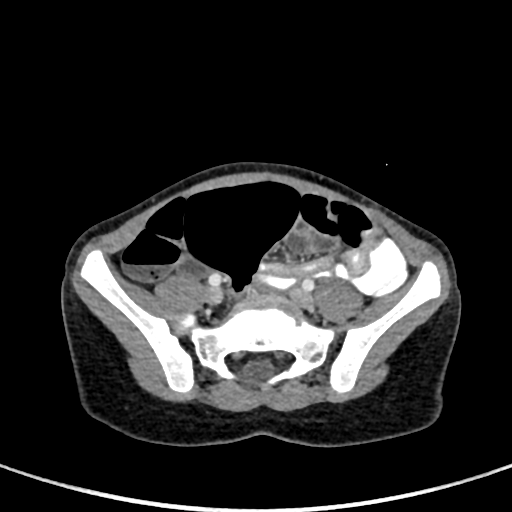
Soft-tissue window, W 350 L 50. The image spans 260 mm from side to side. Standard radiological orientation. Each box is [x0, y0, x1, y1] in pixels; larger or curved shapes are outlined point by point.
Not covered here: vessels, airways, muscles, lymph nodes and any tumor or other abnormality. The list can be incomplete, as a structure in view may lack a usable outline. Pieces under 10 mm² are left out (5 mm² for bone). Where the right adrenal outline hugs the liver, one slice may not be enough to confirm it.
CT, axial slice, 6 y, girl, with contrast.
On this slice:
[{"structure": "small intestine", "location": ["outline 306,192 346,200 368,212 399,248 407,267 405,282 379,297 365,295 349,281 330,276 307,277 291,287 275,291 257,288 255,278 264,262 300,264 325,255 324,252 296,254 284,241 300,218"]},
{"structure": "large intestine", "location": ["outline 258,180 291,184 298,189 301,204 291,230 264,255 253,282 239,296 231,293 228,278 215,268 200,279 172,273 152,283 136,281 124,274 120,265 122,251 143,222 162,205 179,195 187,199 199,190"]},
{"structure": "bones", "location": ["outline 96,250 101,253 110,273 125,294 150,315 163,319 170,333 189,356 193,383 186,391 177,391 170,386 160,361 139,328 82,275 86,258", "[184, 317, 193, 325]", "outline 267,309 283,312 298,325 306,323 331,331 333,335 325,356 316,366 293,377 273,381 288,371 295,361 291,352 282,349 242,349 226,354 223,361 229,377 224,377 203,364 192,339 195,329 211,330 245,310", "outline 427,262 436,268 439,275 438,295 426,300 396,320 372,344 359,367 353,385 346,391 335,389 330,380 332,366 342,349 347,333 353,328 360,328 374,322 392,309 412,287"]},
{"structure": "skin surface", "location": ["outline 236,162 285,164 325,175 424,228 446,246 457,275 461,314 441,410 429,426 393,439 337,448 307,447 268,437 204,447 175,447 126,437 100,423 85,410 76,390 60,302 64,267 72,246 95,224 198,172"]}]